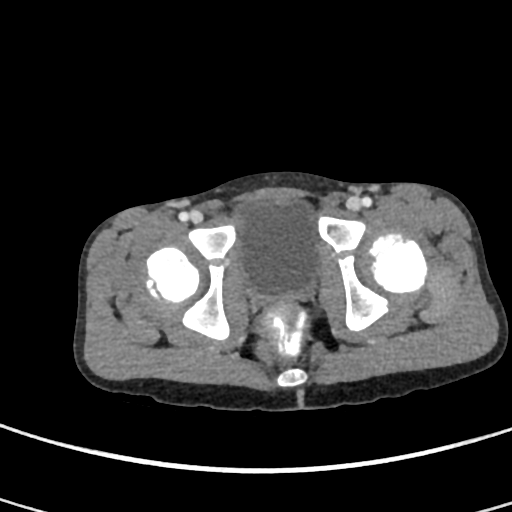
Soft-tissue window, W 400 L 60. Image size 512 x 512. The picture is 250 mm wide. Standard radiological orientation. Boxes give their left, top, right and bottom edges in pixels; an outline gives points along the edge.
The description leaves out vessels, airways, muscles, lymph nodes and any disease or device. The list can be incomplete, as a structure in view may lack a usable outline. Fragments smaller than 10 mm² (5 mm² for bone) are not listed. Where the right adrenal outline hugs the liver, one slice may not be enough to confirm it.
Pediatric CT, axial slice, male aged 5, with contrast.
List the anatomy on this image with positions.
[{"structure": "urinary bladder", "location": ["outline (270, 201) (300, 201) (307, 204) (314, 214) (321, 270) (314, 289) (307, 295) (261, 298) (248, 288) (242, 278) (238, 259) (239, 211) (256, 202)"], "area": "17.4 cm²"},
{"structure": "rectum", "location": ["outline (279, 298) (291, 298) (297, 301) (311, 320) (307, 338) (297, 360) (288, 365) (278, 362) (254, 322) (257, 314) (266, 303)"], "area": "6.3 cm²"},
{"structure": "right femoral head", "location": ["left=146, top=247, right=198, bottom=302"], "area": "5.6 cm²"},
{"structure": "left femoral head", "location": ["outline (387, 233) (398, 233) (418, 245) (426, 265) (425, 280) (419, 289) (410, 292) (393, 292) (381, 287) (375, 281) (369, 267) (373, 259) (370, 247) (378, 237)"], "area": "6.6 cm²"},
{"structure": "other bones", "location": ["outline (210, 265) (223, 266) (221, 287) (222, 306) (229, 328) (229, 333) (224, 339) (216, 339) (207, 336) (187, 327) (182, 321) (184, 314) (207, 293) (211, 281)", "left=188, top=225, right=235, bottom=259", "left=278, top=369, right=306, bottom=385", "left=318, top=217, right=365, bottom=252", "outline (350, 255) (353, 256) (353, 268) (358, 281) (364, 287) (383, 297) (387, 301) (386, 306) (388, 309) (368, 326) (357, 331) (351, 330) (346, 324) (346, 294) (338, 261) (339, 259) (343, 259)"]},
{"structure": "skin surface", "location": ["outline (282, 171) (307, 172) (354, 183) (419, 182) (453, 195) (469, 211) (479, 231) (489, 274) (510, 315) (510, 345) (486, 369) (446, 385) (361, 405) (311, 411) (222, 411) (198, 406) (182, 407) (114, 393) (91, 383) (76, 363) (74, 324) (80, 258) (86, 241) (98, 226) (116, 213) (134, 206) (194, 194) (250, 174)"]}]